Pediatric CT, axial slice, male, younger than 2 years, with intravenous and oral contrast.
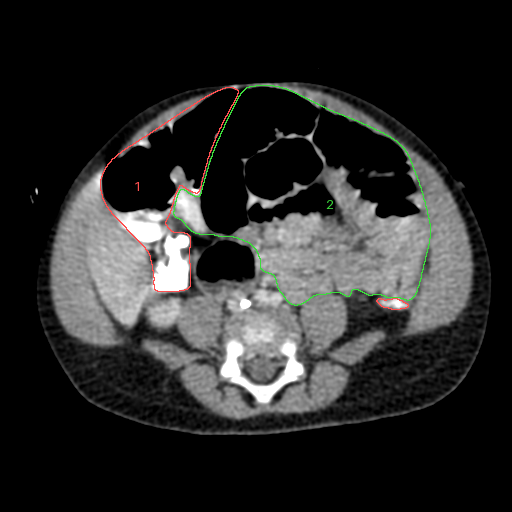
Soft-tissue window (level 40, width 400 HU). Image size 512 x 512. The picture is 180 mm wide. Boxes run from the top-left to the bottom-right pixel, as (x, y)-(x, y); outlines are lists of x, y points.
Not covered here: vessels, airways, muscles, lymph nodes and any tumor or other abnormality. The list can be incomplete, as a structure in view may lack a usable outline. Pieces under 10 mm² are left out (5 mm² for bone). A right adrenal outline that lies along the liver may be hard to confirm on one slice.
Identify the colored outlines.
1: large intestine
2: small intestine
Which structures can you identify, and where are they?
Liver: outline (96, 189) (109, 214) (140, 246) (149, 266) (149, 293) (134, 322) (128, 327) (107, 308) (88, 269) (86, 236); 6.6 cm²
Duodenum: outline (223, 238) (245, 243) (257, 257) (257, 276) (252, 290) (248, 293) (233, 297) (215, 297) (203, 292) (196, 284) (194, 260) (197, 254) (210, 242); 4.0 cm²
Small intestine: outline (255, 85) (291, 90) (383, 132) (405, 149) (419, 181) (430, 223) (421, 278) (411, 299) (368, 295) (353, 289) (349, 296) (331, 292) (314, 295) (301, 304) (291, 304) (279, 291) (274, 276) (260, 268) (258, 254) (248, 242) (232, 236) (195, 233) (174, 216) (180, 189) (195, 196) (200, 194) (212, 152) (238, 96) (246, 87); 46.1 cm²
Large intestine: outline (225, 87) (233, 87) (238, 93) (209, 153) (200, 189) (195, 193) (180, 185) (165, 222) (172, 231) (190, 236) (190, 286) (179, 291) (157, 291) (148, 252) (106, 206) (100, 179) (107, 164) (122, 150) (200, 99); (376, 298)-(408, 309); 15.8 cm²
Right kidney: outline (169, 297) (176, 297) (180, 301) (179, 312) (171, 325) (168, 327) (158, 327) (148, 319) (146, 315) (146, 307) (153, 302) (163, 300); 1.0 cm²
Bones: outline (232, 340) (238, 342) (243, 349) (236, 358) (240, 372) (239, 374) (254, 386) (270, 386) (284, 374) (289, 357) (282, 352) (281, 348) (287, 341) (295, 346) (293, 357) (301, 365) (303, 371) (295, 379) (284, 383) (278, 388) (271, 395) (268, 401) (261, 402) (245, 386) (232, 381) (230, 377) (225, 377) (221, 373) (222, 367) (227, 358) (227, 345); (244, 315)-(274, 343)
Skin surface: outline (274, 80) (329, 86) (377, 106) (417, 135) (463, 185) (485, 241) (491, 271) (487, 324) (473, 364) (449, 394) (428, 407) (362, 423) (283, 433) (200, 435) (143, 425) (98, 408) (87, 401) (67, 377) (48, 343) (38, 314) (36, 282) (40, 255) (62, 198) (100, 147) (149, 106) (195, 88)